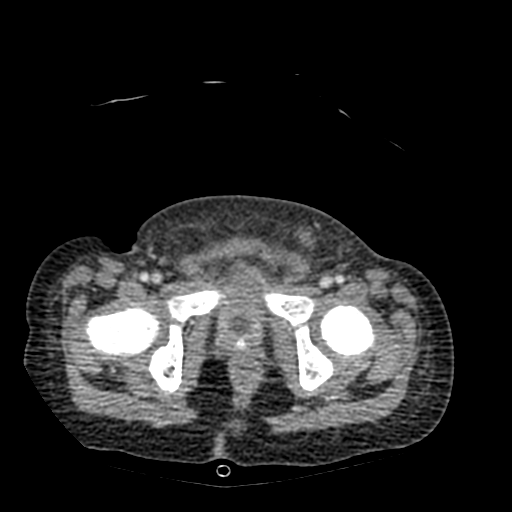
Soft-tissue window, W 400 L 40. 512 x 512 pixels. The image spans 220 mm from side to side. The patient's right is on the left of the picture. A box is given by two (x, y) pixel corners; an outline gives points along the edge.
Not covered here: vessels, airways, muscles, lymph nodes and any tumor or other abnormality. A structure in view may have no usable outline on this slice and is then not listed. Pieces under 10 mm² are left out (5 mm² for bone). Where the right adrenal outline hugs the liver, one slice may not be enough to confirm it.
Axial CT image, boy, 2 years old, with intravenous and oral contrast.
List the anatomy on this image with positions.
Bladder at (222, 312)-(255, 345). The rectum is at (229, 356)-(260, 394). Upper right femur: outline (128, 308) (144, 310) (157, 319) (158, 332) (155, 340) (145, 350) (134, 354) (112, 355) (97, 350) (93, 346) (86, 329) (88, 320) (92, 317) (114, 314). Upper left femur: (323, 306)-(373, 354). Remaining bones at (149, 325)-(183, 392); (168, 290)-(220, 321); (265, 293)-(313, 325); outline (301, 326) (307, 327) (311, 343) (331, 362) (333, 368) (331, 375) (312, 390) (304, 389) (299, 382) (299, 360) (295, 333). Body surface (skin): outline (224, 194) (278, 198) (318, 209) (341, 222) (378, 252) (412, 266) (431, 283) (449, 321) (454, 370) (445, 410) (424, 437) (400, 448) (313, 467) (193, 464) (157, 461) (97, 449) (81, 441) (61, 421) (36, 386) (25, 357) (27, 297) (39, 266) (53, 250) (70, 240) (90, 237) (113, 246) (123, 246) (160, 210) (184, 200).